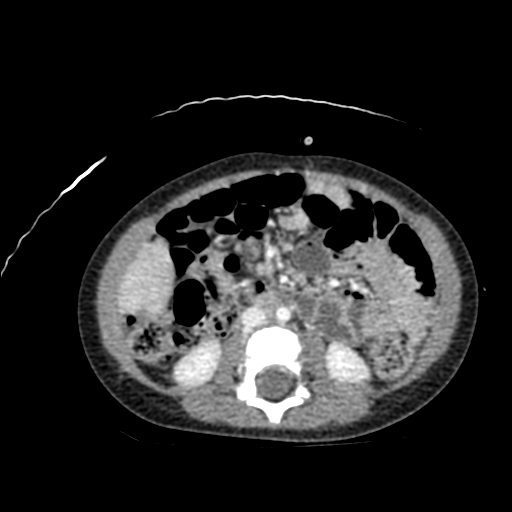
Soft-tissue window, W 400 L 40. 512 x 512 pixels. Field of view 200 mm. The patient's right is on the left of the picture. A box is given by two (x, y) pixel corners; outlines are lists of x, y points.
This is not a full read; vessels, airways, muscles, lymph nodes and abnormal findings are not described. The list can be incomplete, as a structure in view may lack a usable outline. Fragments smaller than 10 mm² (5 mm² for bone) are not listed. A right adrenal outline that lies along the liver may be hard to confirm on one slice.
Axial CT, girl, younger than 2 years, contrast-enhanced.
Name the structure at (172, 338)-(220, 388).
Right kidney.
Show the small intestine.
Outline (255, 231) (263, 232) (265, 238) (259, 258) (253, 261) (253, 267) (265, 280) (267, 288) (251, 297) (238, 297) (224, 288) (214, 267) (214, 243) (219, 239) (237, 238) (243, 233); outline (314, 180) (353, 188) (370, 197) (374, 214) (373, 238) (383, 244) (391, 257) (408, 272) (411, 292) (430, 310) (427, 332) (418, 345) (402, 332) (380, 333) (359, 346) (335, 339) (325, 340) (297, 313) (299, 301) (305, 296) (333, 288) (369, 291) (368, 282) (363, 277) (309, 277) (297, 270) (290, 260) (294, 244) (305, 236) (281, 229) (277, 217) (296, 206); about 26.3 cm² on this slice.
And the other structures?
- Liver: outline (155, 241) (162, 242) (172, 266) (173, 284) (168, 298) (154, 310) (128, 310) (119, 307) (116, 298) (126, 268) (140, 250); about 4.5 cm² on this slice
- Duodenum: (251, 295)-(290, 307)
- Large intestine: outline (280, 172) (296, 172) (305, 177) (307, 184) (297, 202) (275, 209) (259, 229) (242, 231) (234, 236) (219, 235) (210, 241) (211, 267) (224, 293) (237, 301) (241, 309) (229, 335) (205, 337) (170, 363) (147, 364) (138, 360) (130, 348) (124, 319) (128, 314) (143, 315) (162, 309) (171, 298) (176, 281) (168, 246) (160, 238) (148, 239) (155, 223) (172, 209) (210, 190) (244, 178); (370, 335)-(415, 379); outline (374, 200) (382, 200) (397, 209) (423, 240) (431, 256) (437, 280) (437, 291) (431, 302) (424, 303) (417, 297) (413, 290) (410, 271) (392, 254) (387, 242) (379, 241) (376, 238); about 28.7 cm² on this slice
- Left kidney: (325, 341)-(370, 383); about 2.2 cm² on this slice
- Skeleton: outline (272, 328) (285, 330) (295, 336) (300, 346) (295, 361) (299, 364) (300, 369) (297, 374) (285, 365) (271, 364) (263, 367) (254, 376) (256, 396) (267, 402) (277, 404) (294, 396) (300, 385) (309, 394) (302, 399) (300, 404) (288, 407) (277, 423) (271, 422) (261, 408) (248, 405) (237, 395) (237, 388) (244, 381) (246, 374) (244, 364) (247, 357) (248, 341) (256, 333)
- Outer skin contour: outline (250, 151) (334, 155) (377, 168) (430, 201) (462, 237) (479, 283) (475, 331) (453, 378) (415, 413) (346, 444) (281, 447) (264, 441) (195, 434) (154, 425) (118, 403) (94, 374) (80, 341) (76, 304) (84, 268) (99, 241) (128, 209) (167, 181) (213, 160)